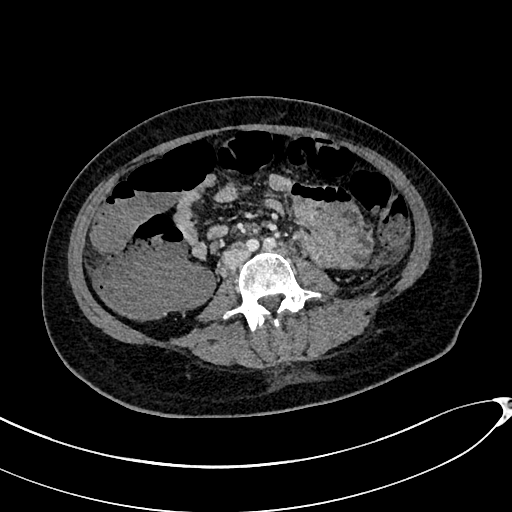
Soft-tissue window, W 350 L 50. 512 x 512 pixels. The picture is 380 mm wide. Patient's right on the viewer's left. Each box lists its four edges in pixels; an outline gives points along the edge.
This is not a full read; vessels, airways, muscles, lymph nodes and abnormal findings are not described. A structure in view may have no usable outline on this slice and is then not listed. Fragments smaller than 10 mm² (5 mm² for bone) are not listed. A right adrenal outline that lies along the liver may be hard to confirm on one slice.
CT, axial slice, female aged 15, contrast given.
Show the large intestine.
Outline (241, 129) (271, 130) (282, 134) (286, 141) (299, 135) (332, 139) (356, 154) (356, 168) (368, 167) (384, 173) (402, 193) (409, 207) (411, 237) (407, 253) (391, 253) (381, 243) (377, 234) (378, 218) (351, 195) (347, 187) (348, 173) (342, 177) (323, 175) (292, 165) (284, 156) (251, 175) (216, 167) (201, 184) (184, 193) (165, 213) (172, 217) (187, 241) (188, 260) (212, 271) (215, 278) (212, 295) (199, 307) (170, 311) (153, 321) (130, 320) (111, 310) (91, 284) (90, 265) (100, 252) (92, 247) (88, 238) (92, 219) (107, 193) (125, 173) (170, 148) (195, 139) (209, 140) (217, 147).
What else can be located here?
- Small intestine: outline (210, 174) (214, 174) (217, 176) (216, 181) (213, 185) (209, 186) (191, 206) (192, 220) (198, 235) (198, 240) (200, 242) (204, 242) (206, 247) (207, 258) (205, 261) (201, 261) (194, 257) (192, 254) (192, 250) (188, 240) (184, 232) (174, 219) (173, 215) (180, 198) (184, 194) (195, 190) (202, 185); left=206, top=223, right=228, bottom=241; left=213, top=183, right=238, bottom=202; left=264, top=198, right=284, bottom=216; outline (272, 173) (308, 184) (344, 188) (357, 204) (373, 235) (374, 251) (369, 263) (358, 269) (333, 270) (310, 262) (293, 239) (294, 231) (300, 228) (292, 216) (289, 195) (268, 185) (267, 180)
- Bones: outline (262, 253) (280, 255) (288, 262) (297, 284) (303, 290) (319, 295) (308, 297) (303, 305) (294, 312) (287, 308) (278, 311) (285, 298) (281, 292) (259, 297) (257, 302) (269, 313) (262, 315) (262, 324) (257, 324) (253, 330) (242, 312) (230, 315) (227, 312) (242, 304) (239, 278) (243, 266)
- Skin surface: outline (238, 96) (275, 96) (329, 106) (378, 128) (412, 152) (451, 195) (473, 235) (481, 266) (477, 298) (455, 342) (445, 353) (344, 399) (246, 417) (162, 417) (130, 409) (97, 392) (77, 377) (62, 361) (50, 340) (42, 310) (42, 265) (52, 222) (78, 174) (123, 133) (179, 106)